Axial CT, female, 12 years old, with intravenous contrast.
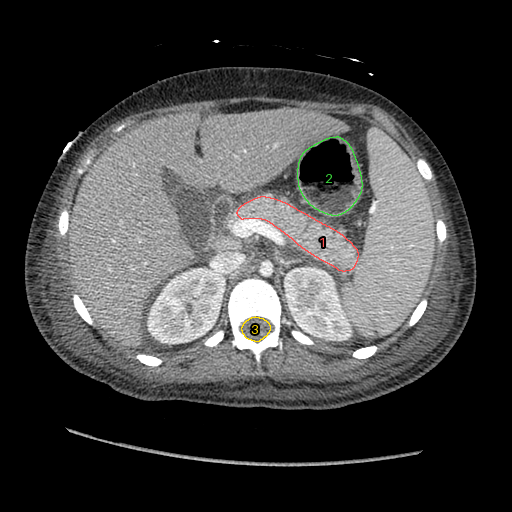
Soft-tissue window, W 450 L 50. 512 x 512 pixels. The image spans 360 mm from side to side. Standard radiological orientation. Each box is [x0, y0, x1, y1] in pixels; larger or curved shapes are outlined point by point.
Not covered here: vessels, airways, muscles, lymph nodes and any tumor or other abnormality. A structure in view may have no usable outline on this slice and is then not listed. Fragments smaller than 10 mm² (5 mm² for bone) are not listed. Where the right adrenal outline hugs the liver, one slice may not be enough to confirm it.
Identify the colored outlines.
1: pancreas
2: stomach
3: spinal canal
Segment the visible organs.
- Spinal canal: [241, 316, 270, 341]
- Liver: outline 278,108 300,108 324,114 348,127 316,139 274,177 246,191 208,186 174,167 165,166 159,175 161,188 177,215 180,233 195,253 195,258 189,266 165,277 150,293 143,312 144,341 141,346 130,349 116,341 82,299 71,263 74,204 92,164 123,134 160,116 184,111 227,114
- Gallbladder: outline 166,168 173,170 187,181 200,187 207,198 211,219 207,239 203,246 192,245 184,235 180,215 168,199 163,186 162,175
- Spleen: outline 372,126 386,133 415,165 429,196 434,226 433,260 420,299 400,327 374,338 364,337 356,331 340,294 340,288 352,279 356,271 376,200 370,185 370,156 366,146 366,135
- Stomach: outline 336,136 345,140 351,147 359,167 362,187 358,198 348,210 338,215 331,215 314,208 304,198 298,186 297,168 300,156 306,149 326,138
- Pancreas: outline 260,196 285,202 342,234 357,249 358,257 354,267 345,271 338,270 302,248 268,221 260,218 241,219 236,213 238,208
- Duodenum: [211, 195, 234, 247]
- Right kidney: outline 198,266 208,267 226,279 217,321 203,335 189,341 165,343 154,338 147,328 147,317 154,300 175,276
- Left kidney: outline 303,266 320,268 333,280 339,301 352,329 351,336 347,339 326,340 315,337 308,333 293,316 286,302 284,279 290,271
- Bones: [58, 211, 68, 234]; outline 75,295 82,301 87,309 90,315 89,316 92,319 91,323 88,323 77,312 74,306 73,299; [137, 354, 161, 366]; [205, 331, 223, 346]; outline 248,279 261,280 270,285 277,295 281,310 277,345 264,348 258,354 258,360 256,354 251,349 240,349 234,343 235,338 228,313 228,303 232,291 239,283 with a hole 254,316 264,317 273,327 271,333 258,343 251,342 239,328 244,319; [292, 331, 312, 344]; [353, 346, 376, 358]; outline 424,300 426,302 426,307 423,313 414,324 410,325 409,321 414,310; [417, 160, 431, 179]; [436, 221, 446, 240]
- Skin surface: outline 226,66 304,70 364,86 400,108 441,154 459,192 471,231 475,254 475,293 459,337 446,355 419,378 379,397 329,409 150,401 124,395 75,370 42,336 28,304 24,260 34,213 65,147 131,94 172,76